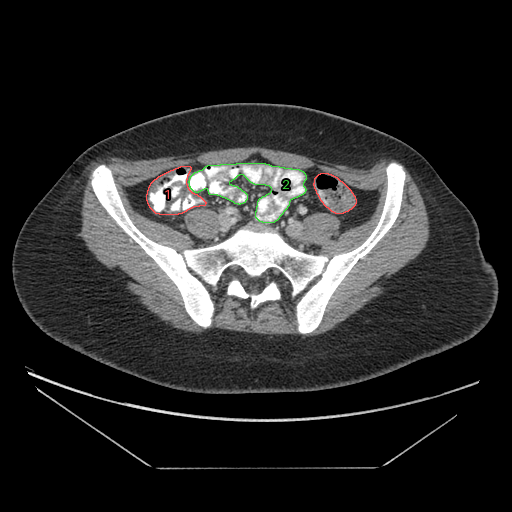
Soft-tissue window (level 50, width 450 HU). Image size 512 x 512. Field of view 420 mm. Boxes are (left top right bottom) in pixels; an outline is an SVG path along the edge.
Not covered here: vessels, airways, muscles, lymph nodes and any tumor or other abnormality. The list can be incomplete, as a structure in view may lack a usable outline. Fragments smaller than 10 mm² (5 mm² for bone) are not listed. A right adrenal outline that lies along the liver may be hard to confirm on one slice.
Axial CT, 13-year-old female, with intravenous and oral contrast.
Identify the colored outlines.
1: large intestine
2: small intestine
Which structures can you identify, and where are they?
| Structure | Location |
|---|---|
| Large intestine | (146 166 206 214); (313 173 356 213) |
| Small intestine | outline M236 163H265L299 169L306 175L303 183L306 190L290 200L289 205L277 220L262 222L255 217V211L258 199L270 192L271 188L268 185L254 184L242 174L238 175L229 183L247 194L245 202L240 204L216 194H209L206 188L198 192L190 188L188 182L190 176L205 166Z |
| Skeleton | outline M393 163L405 173L395 221L357 260L328 300L318 325L305 333L298 329L297 306L322 278L321 273L294 294L289 278L281 271L276 273L274 266L252 275L241 265L230 264L213 284L186 264V269L203 286L213 305L209 325H200L187 312L177 286L109 214L91 184L94 171L101 165L106 167L111 172L125 212L136 228L148 239L175 250L185 262V250L217 245L239 230L246 229L257 233H276L299 252L326 257L323 273L335 255L359 247L375 229L387 193L386 169Z; outline M235 280L239 282L244 291L248 295L247 297L243 298L228 293L229 285Z; outline M271 283L275 284L279 292V298L267 299L253 307L251 304L252 296L260 294Z |
| Outer skin contour | outline M236 102L290 104L320 110L388 134L418 152L464 204L477 225L481 250L493 268L498 284L497 302L485 326L467 341L447 351L377 377L342 387L278 393H197L163 387L88 357L40 329L26 313L16 293L12 258L25 221L70 165L91 146L144 122L183 110Z |